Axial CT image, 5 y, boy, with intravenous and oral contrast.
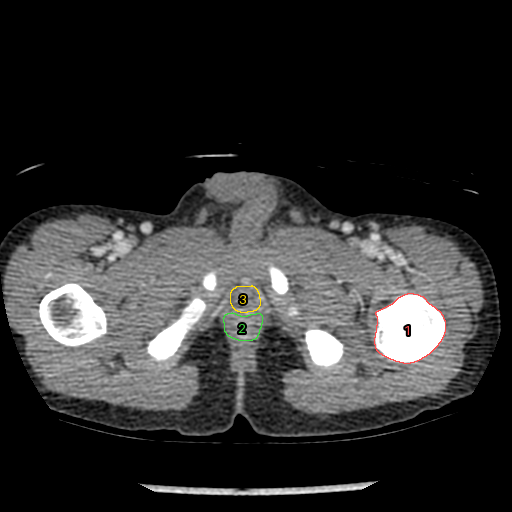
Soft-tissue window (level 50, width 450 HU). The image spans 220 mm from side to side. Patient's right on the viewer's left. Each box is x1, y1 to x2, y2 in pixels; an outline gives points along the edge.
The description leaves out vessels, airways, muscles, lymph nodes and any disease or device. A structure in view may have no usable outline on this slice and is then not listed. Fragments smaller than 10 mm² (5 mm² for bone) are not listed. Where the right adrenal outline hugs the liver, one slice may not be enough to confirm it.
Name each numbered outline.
1: left proximal femur
2: rectum
3: prostate
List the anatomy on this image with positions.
| Structure | Location |
|---|---|
| Right proximal femur | outline [67, 284, 76, 284, 86, 291, 104, 313, 106, 322, 104, 335, 76, 348, 64, 346, 52, 339, 44, 328, 38, 310, 40, 300, 45, 294] |
| Rectum | x1=223 y1=312 x2=262 y2=340 |
| Prostate | x1=230 y1=285 x2=260 y2=312 |
| Left proximal femur | outline [407, 293, 423, 296, 441, 312, 445, 320, 445, 332, 441, 341, 429, 354, 417, 361, 403, 363, 390, 359, 376, 350, 374, 337, 377, 317, 375, 312] |
| Other bones | outline [195, 298, 199, 298, 205, 304, 205, 308, 197, 320, 187, 330, 174, 353, 166, 359, 157, 360, 148, 352, 149, 343, 160, 332, 177, 321, 184, 313, 184, 310]; x1=203 y1=273 x2=215 y2=290; x1=270 y1=267 x2=287 y2=294; x1=305 y1=329 x2=342 y2=367 |
| Skin surface | outline [231, 170, 260, 171, 289, 179, 341, 212, 427, 217, 451, 224, 468, 234, 490, 263, 499, 303, 497, 337, 472, 389, 445, 407, 400, 423, 363, 432, 317, 437, 272, 437, 243, 425, 209, 436, 130, 431, 78, 419, 55, 409, 32, 379, 1, 305, 4, 300, 0, 271, 1, 235, 30, 214, 58, 205, 93, 204, 147, 212, 162, 211, 205, 178] |